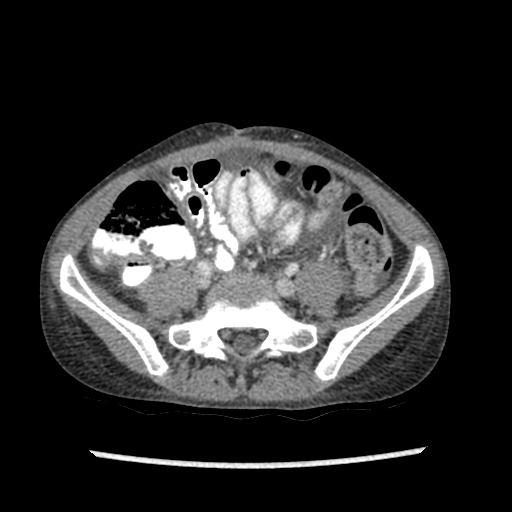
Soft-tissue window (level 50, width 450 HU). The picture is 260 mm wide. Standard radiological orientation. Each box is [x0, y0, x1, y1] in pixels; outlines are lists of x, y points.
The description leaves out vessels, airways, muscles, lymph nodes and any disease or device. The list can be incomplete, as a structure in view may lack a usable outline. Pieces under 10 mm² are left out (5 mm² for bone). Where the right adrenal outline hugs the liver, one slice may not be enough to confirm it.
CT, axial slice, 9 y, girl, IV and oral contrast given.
On this slice:
The small bowel is at outline 212,156 220,158 222,166 231,171 246,164 254,165 282,200 296,198 313,211 330,211 327,221 318,231 303,229 298,244 291,251 266,239 250,240 238,251 232,269 227,273 219,271 204,253 192,223 161,177 172,164 192,163; area 26.0 cm². The large bowel is at outline 144,176 156,178 183,214 195,241 197,257 190,261 162,263 138,287 132,288 121,281 117,272 95,267 90,262 89,252 96,229 114,200 127,185; outline 276,157 291,158 301,164 314,163 332,170 338,182 358,191 379,211 389,234 393,256 391,273 381,290 368,296 353,293 354,270 348,258 341,212 337,208 322,208 313,197 298,192 288,183 270,181 265,165; area 36.4 cm². Bone at outline 68,254 71,256 84,282 102,303 117,315 142,327 150,335 167,365 167,369 161,375 149,372 138,351 114,325 61,289 60,269 63,259; outline 264,300 273,302 293,320 314,326 317,340 315,344 299,352 279,350 279,355 270,355 270,348 259,348 269,333 265,328 221,327 216,333 224,345 220,349 224,355 222,359 206,357 193,348 177,347 169,340 168,331 171,326 201,319 215,302 245,309; outline 417,245 423,247 429,255 433,270 433,285 373,327 345,357 336,375 330,379 322,380 315,370 326,354 331,341 340,330 369,319 393,299 408,274. The body surface (skin) is at outline 211,122 235,126 279,126 319,138 373,172 428,222 447,261 450,313 439,358 416,386 381,401 308,410 208,409 107,395 83,384 58,363 46,342 39,308 41,263 55,227 83,195 128,160 181,130.